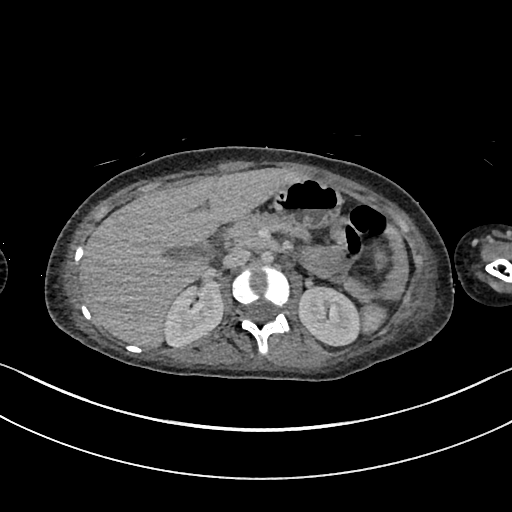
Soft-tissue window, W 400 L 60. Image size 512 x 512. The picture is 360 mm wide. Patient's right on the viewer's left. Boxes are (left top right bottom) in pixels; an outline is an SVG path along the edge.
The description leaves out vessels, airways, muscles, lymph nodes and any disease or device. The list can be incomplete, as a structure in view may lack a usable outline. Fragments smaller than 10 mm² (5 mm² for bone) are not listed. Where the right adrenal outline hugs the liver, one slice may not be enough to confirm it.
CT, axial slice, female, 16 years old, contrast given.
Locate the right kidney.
Outline M209 282H215L220 291L223 306L220 321L212 330L192 343L180 347L169 345L164 336V328L166 316L173 301L191 286L199 287Z.
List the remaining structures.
- Liver: outline M266 168L291 170L300 177L249 211L222 224L207 238L176 243L160 252L170 262L205 265L201 274L179 291L169 304L163 319L160 345L145 347L129 343L111 335L100 325L82 294L79 268L88 238L108 216L122 206L155 192L217 176Z
- Gallbladder: (162 243 214 263)
- Pancreas: outline M250 214H265L293 220L307 230L311 239L309 243L306 244L288 231H272L267 226H263L257 231V234L261 238L275 240L279 244L278 251L267 250L255 253L239 248H226L224 245V235L227 229L236 219Z
- Vertebral canal: (247 299 276 322)
- Stomach: (274 179 341 228)
- Small bowel: outline M358 204H365L386 215L398 229L405 244L408 259L405 289L396 300L386 304L359 303L338 285L310 274L298 260L302 248L345 244L348 214Z with a hole M375 236H384L388 240L393 265L382 284L374 290H368L348 272L359 257L363 244Z; (373 240 388 273)
- Left kidney: outline M318 286L328 287L339 292L354 305L359 323L357 335L350 343L340 346L324 343L318 340L301 322L298 314L300 298L308 289Z
- Large bowel: (329 217 346 244); (360 305 387 335)
- Bone: (76 249 82 259); (82 307 89 317); (128 346 139 351); (234 271 256 303); outline M279 314L283 315L285 318L288 328L285 331L274 332L270 334L267 338V349L265 352H262L258 346V342L254 335L250 331L245 329L242 326V323L245 320H248L259 329H261L265 325L274 321Z; (265 268 288 304); (486 259 511 281)
- Body surface (skin): outline M218 146L279 148L327 156L372 170L402 188L428 216L448 254L454 293L451 312L443 327L415 349L330 381L169 375L113 359L63 331L48 311L44 284L54 244L77 208L105 182L142 162L186 150Z; outline M487 224H503L511 227L510 305H487L469 296L459 280L455 267V250L461 238L474 228Z